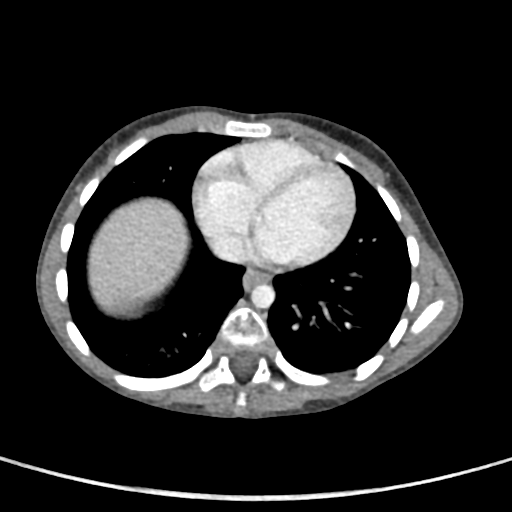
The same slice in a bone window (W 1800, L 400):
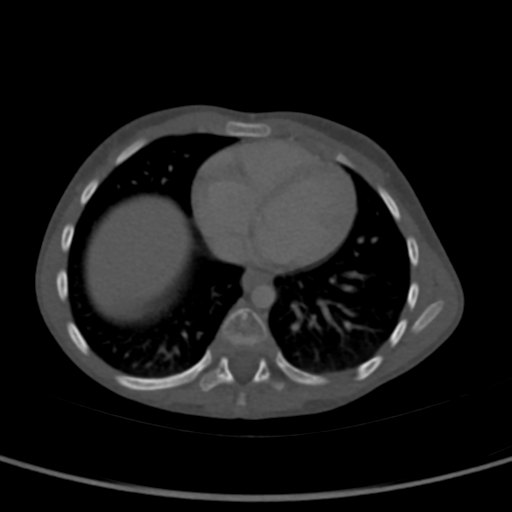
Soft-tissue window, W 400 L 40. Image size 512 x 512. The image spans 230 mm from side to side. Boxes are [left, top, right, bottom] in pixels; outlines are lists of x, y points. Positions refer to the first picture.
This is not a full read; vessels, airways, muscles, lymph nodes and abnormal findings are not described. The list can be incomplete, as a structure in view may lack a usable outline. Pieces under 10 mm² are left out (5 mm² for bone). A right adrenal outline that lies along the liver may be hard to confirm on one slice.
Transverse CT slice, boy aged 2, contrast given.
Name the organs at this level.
Right lung, liver, heart, vertebral canal, esophagus and left lung.
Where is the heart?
Outline 269,138 297,142 337,167 349,179 354,194 353,215 336,246 312,263 281,273 271,273 214,255 192,204 194,180 205,162 232,146.
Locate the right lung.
Outline 191,133 231,136 237,140 212,154 198,168 191,184 190,217 170,199 151,194 132,197 109,210 93,230 85,252 87,293 101,314 117,322 143,320 156,314 170,301 184,275 195,247 194,229 214,258 241,268 241,295 225,315 202,356 191,366 162,376 132,375 100,358 76,325 68,299 68,253 80,214 115,167 158,138.
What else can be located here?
Liver: outline 152,198 166,201 182,217 190,236 189,255 172,288 154,306 135,317 109,315 99,308 88,287 86,264 91,241 104,221 117,209 137,200
Vertebral canal: [228, 350, 258, 380]
Esophagus: [243, 268, 270, 290]
Left lung: outline 351,172 358,174 377,193 404,238 409,259 409,286 395,326 370,357 352,367 317,372 292,364 272,335 268,316 277,298 274,279 317,266 343,243 358,211 with a hole 318,299 328,303 338,330 324,318 with a hole 293,302 298,303 304,316 297,332 290,328 296,319 291,308
Bone: [56, 271, 67, 299]; [61, 224, 73, 249]; [67, 323, 87, 353]; [80, 180, 97, 203]; [117, 139, 143, 161]; outline 207,352 209,352 211,355 209,363 193,379 174,387 145,391 131,389 120,384 117,380 119,376 129,376 135,378 165,378 173,376 184,372 194,366; outline 222,358 225,358 227,360 229,370 233,377 232,381 229,383 219,383 208,390 204,390 200,385 201,380 203,377 212,372 219,365; [225, 308, 265, 344]; [226, 122, 269, 136]; [254, 361, 269, 382]; outline 279,354 291,366 296,369 308,374 319,376 323,378 325,381 317,385 308,385 295,381 289,377 277,364 276,357; [337, 155, 347, 163]; [357, 356, 381, 379]; [379, 188, 399, 218]; [390, 320, 407, 345]; [408, 237, 419, 264]; [408, 283, 419, 307]; [412, 301, 442, 332]
Body surface (skin): outline 187,106 308,114 354,130 379,146 413,191 457,277 462,297 461,312 448,336 412,367 346,403 312,413 267,418 212,417 163,409 111,389 79,366 53,335 38,302 37,265 50,221 79,169 104,141 144,116